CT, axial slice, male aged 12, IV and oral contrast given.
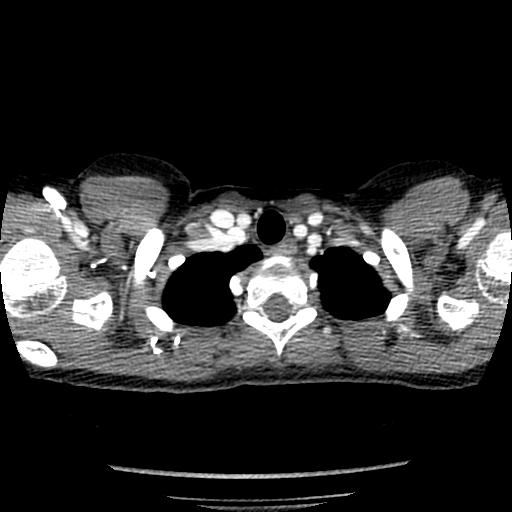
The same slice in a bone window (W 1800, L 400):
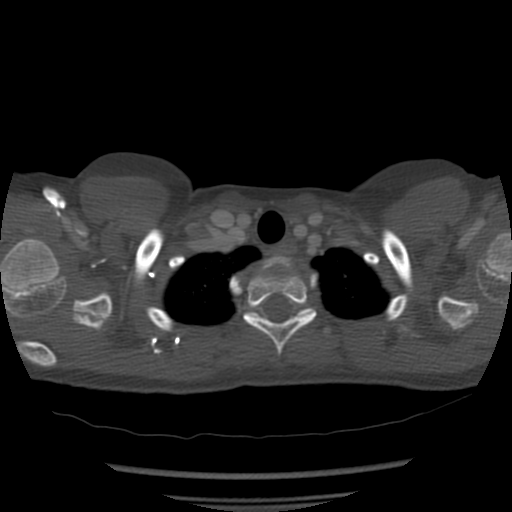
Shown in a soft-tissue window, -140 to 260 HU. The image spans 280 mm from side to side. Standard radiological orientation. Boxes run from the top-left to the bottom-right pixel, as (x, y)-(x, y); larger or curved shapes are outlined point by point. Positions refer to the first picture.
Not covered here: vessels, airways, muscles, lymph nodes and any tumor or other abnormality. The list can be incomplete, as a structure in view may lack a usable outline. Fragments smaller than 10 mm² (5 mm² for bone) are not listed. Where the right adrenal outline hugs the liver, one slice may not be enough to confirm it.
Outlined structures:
- Spinal canal: (265, 297)-(290, 320)
- Right lung: outline (241, 246) (253, 246) (261, 255) (233, 273) (228, 280) (234, 307) (231, 316) (221, 323) (211, 325) (183, 323) (171, 317) (164, 306) (164, 292) (179, 268) (197, 254) (227, 254)
- Left lung: outline (331, 248) (346, 248) (352, 251) (375, 273) (389, 296) (381, 312) (357, 319) (347, 319) (338, 317) (324, 306) (320, 289) (320, 274) (311, 262)
- Esophagus: (271, 242)-(296, 255)
- Bones: outline (26, 238) (42, 241) (58, 262) (59, 271) (56, 277) (65, 277) (66, 290) (61, 304) (57, 311) (45, 320) (21, 320) (9, 317) (7, 313) (1, 262) (9, 250); (18, 341)-(56, 366); (72, 292)-(112, 329); outline (152, 228) (158, 229) (163, 235) (162, 245) (157, 257) (142, 280) (142, 283) (136, 283) (133, 275) (136, 250) (147, 233) (147, 231); (146, 306)-(172, 331); (168, 255)-(184, 269); (230, 276)-(242, 294); outline (259, 274) (279, 278) (296, 275) (307, 289) (306, 301) (301, 305) (291, 303) (279, 291) (270, 294) (258, 306) (270, 321) (281, 323) (306, 307) (311, 307) (316, 312) (315, 317) (309, 323) (298, 329) (287, 340) (279, 354) (272, 339) (247, 323) (243, 318) (243, 314) (249, 310) (247, 307) (248, 284) (251, 279); (262, 256)-(290, 269); (310, 273)-(316, 287); (363, 251)-(379, 265); outline (385, 229) (391, 230) (402, 241) (407, 250) (412, 273) (411, 291) (408, 290) (408, 288) (399, 278) (384, 253) (381, 240) (382, 233); (386, 294)-(408, 320); (437, 295)-(478, 329); (477, 232)-(511, 308)
- Skin surface: outline (116, 153) (159, 158) (203, 187) (234, 185) (342, 191) (360, 185) (390, 166) (416, 160) (446, 161) (493, 180) (500, 187) (510, 210) (510, 302) (482, 373) (470, 385) (449, 390) (385, 384) (310, 383) (247, 385) (197, 393) (95, 389) (36, 377) (20, 355) (1, 303) (1, 210) (12, 184) (20, 176) (32, 173) (70, 176) (95, 160)